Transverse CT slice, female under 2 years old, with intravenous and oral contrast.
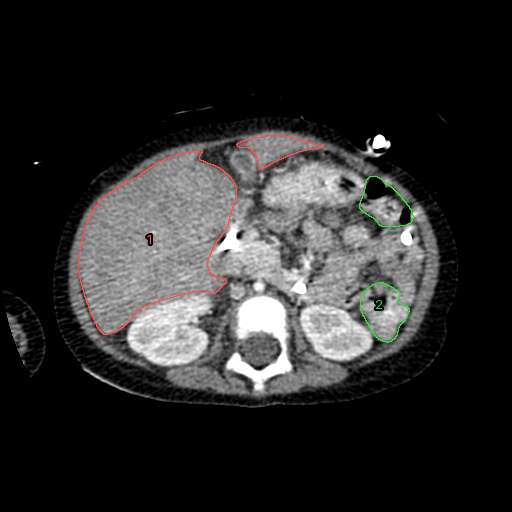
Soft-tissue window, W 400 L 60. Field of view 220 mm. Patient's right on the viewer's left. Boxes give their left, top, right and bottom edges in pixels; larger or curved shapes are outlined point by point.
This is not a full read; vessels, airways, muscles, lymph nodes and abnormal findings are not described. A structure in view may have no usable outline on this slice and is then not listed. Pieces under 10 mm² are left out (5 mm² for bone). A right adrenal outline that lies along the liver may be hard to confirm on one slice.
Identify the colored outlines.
1: liver
2: large bowel
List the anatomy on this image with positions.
- Liver: outline (197, 150) (202, 150) (201, 160) (222, 169) (236, 186) (236, 198) (227, 227) (207, 262) (209, 271) (226, 282) (215, 293) (193, 291) (146, 305) (123, 327) (103, 334) (90, 313) (78, 271) (82, 235) (91, 212) (108, 193) (155, 163); outline (267, 135) (289, 136) (318, 144) (322, 147) (299, 151) (279, 159) (262, 169) (259, 169) (255, 154) (249, 148) (239, 147) (236, 144) (243, 140)
- Right kidney: outline (199, 293) (208, 293) (213, 303) (212, 310) (197, 320) (196, 326) (209, 336) (207, 348) (199, 357) (183, 365) (161, 366) (151, 363) (128, 345) (128, 328) (142, 310)
- Duodenum: outline (236, 217) (246, 217) (250, 219) (257, 227) (261, 235) (260, 237) (247, 239) (239, 243) (235, 250) (235, 261) (243, 277) (228, 278) (212, 272) (209, 262) (214, 250) (227, 232) (231, 221); left=273, top=268, right=310, bottom=299
- Gallbladder: left=229, top=149, right=255, bottom=180
- Pancreas: left=236, top=240, right=280, bottom=281
- Stomach: outline (312, 161) (328, 162) (355, 171) (363, 181) (357, 201) (344, 211) (324, 206) (314, 207) (294, 225) (285, 229) (273, 230) (262, 225) (256, 215) (263, 201) (261, 192) (266, 181) (280, 170)
- Small bowel: outline (319, 210) (362, 218) (380, 228) (416, 225) (422, 241) (424, 264) (410, 305) (401, 301) (402, 293) (396, 286) (382, 279) (370, 282) (361, 290) (357, 300) (358, 318) (334, 303) (304, 301) (313, 281) (308, 273) (290, 260) (287, 246) (305, 217)
- Left kidney: outline (309, 304) (328, 304) (346, 311) (355, 321) (369, 330) (372, 338) (370, 348) (346, 361) (337, 361) (319, 355) (307, 339) (300, 323) (300, 310) (303, 306)
- Large bowel: left=359, top=176, right=413, bottom=226; left=360, top=282, right=409, bottom=342
- Bone: outline (268, 298) (277, 300) (285, 311) (284, 328) (287, 335) (284, 342) (290, 369) (267, 377) (262, 381) (262, 387) (256, 389) (256, 382) (251, 377) (228, 368) (227, 364) (235, 353) (239, 355) (243, 362) (256, 371) (261, 371) (277, 361) (283, 349) (279, 339) (271, 332) (263, 330) (249, 331) (244, 337) (239, 337) (237, 332) (238, 309) (240, 306) (246, 300) (260, 303)
- Body surface (skin): outline (267, 115) (311, 120) (350, 139) (381, 145) (440, 207) (457, 251) (457, 286) (443, 343) (430, 364) (397, 386) (358, 399) (309, 405) (238, 407) (165, 402) (122, 391) (89, 374) (54, 337) (36, 361) (26, 359) (13, 334) (8, 305) (18, 301) (40, 314) (48, 313) (58, 243) (70, 212) (91, 181) (128, 152) (175, 130) (201, 123)